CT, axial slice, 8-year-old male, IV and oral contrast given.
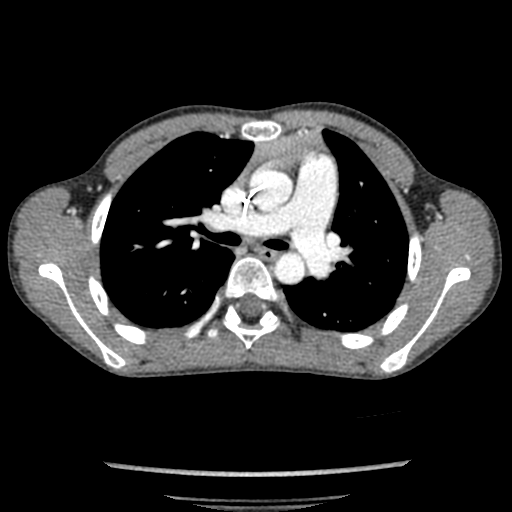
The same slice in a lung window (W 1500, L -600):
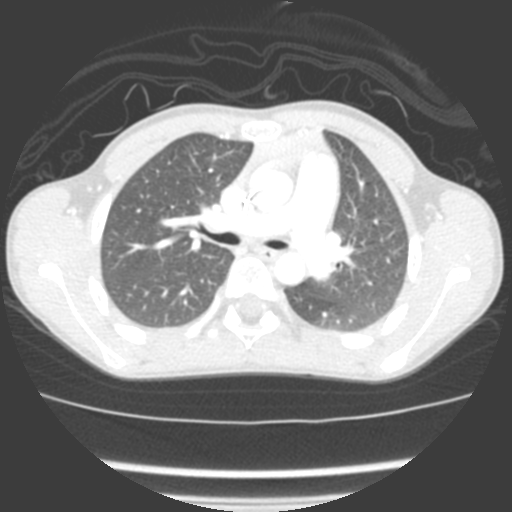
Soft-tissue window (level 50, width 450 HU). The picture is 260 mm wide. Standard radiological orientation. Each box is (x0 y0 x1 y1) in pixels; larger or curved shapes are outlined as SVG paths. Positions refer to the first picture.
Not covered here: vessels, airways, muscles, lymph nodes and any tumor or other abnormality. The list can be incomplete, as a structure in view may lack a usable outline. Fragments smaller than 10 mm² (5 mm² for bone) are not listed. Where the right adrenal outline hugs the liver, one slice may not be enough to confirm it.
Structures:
[{"structure": "right lung", "location": ["outline M194 132L212 134L222 140L249 142L251 153L234 179L219 193L216 202L202 204L194 215L164 217L160 221L173 230L185 227L191 239L190 250L196 252L202 241L211 242L226 248L233 259L223 282L202 313L180 325H143L119 309L104 285L100 258L102 234L110 207L129 178L171 142Z with a hole M166 237H173V243L156 250L153 245Z with a hole M131 243H142L145 247L130 253Z", "(208 232 239 245)"], "area": "47.7 cm²"},
{"structure": "spinal canal", "location": ["(239 294 261 318)"]},
{"structure": "thymus", "location": ["outline M303 133L316 135L321 139L323 145L320 148L310 146H297L268 155H263L257 159L253 156L254 152L264 144L287 136Z"], "area": "2.2 cm²"},
{"structure": "esophagus", "location": ["(260 249 274 262)"]},
{"structure": "left lung", "location": ["outline M326 130L350 140L373 165L391 193L407 233L405 274L393 304L373 322L353 330L322 327L306 321L291 307L284 292L286 287L308 278L325 282L343 264L351 269L355 266L350 256L354 247L348 242L344 244L341 235L332 227L340 199V170L336 156L324 137Z"], "area": "31.1 cm²"},
{"structure": "bones", "location": ["outline M45 263H52L59 268L62 273L65 290L76 311L91 332L106 347L117 354L125 362L123 365L115 367L106 363L102 351L95 340L85 330L73 314L64 291L56 282L40 275L38 269L42 264Z", "outline M91 278H93L101 286L106 295L107 313L105 314H103L98 309L91 296L89 289V280Z", "outline M108 196L109 207L105 217L103 228L97 241H92L91 228L93 217L99 205Z", "(115 324 144 344)", "(203 297 218 321)", "outline M229 307H232L237 314L240 320L237 325L240 328L248 330H260L263 327L260 323V320L267 312H271L277 318V325L271 331L264 333L255 339L247 348L244 341L229 329L224 323L226 320L225 316Z", "(226 257 277 299)", "(242 121 281 142)", "(343 334 371 348)", "outline M456 267L468 268L470 276L466 280H462L452 284L447 290L437 309L436 314L423 332L412 344L407 353L405 362L402 366L390 371L384 370L381 367V364L386 358L405 346L422 328L426 320L432 313L442 294L446 278L449 272Z", "(382 305 407 334)", "(408 237 421 279)"]},
{"structure": "skin surface", "location": ["outline M311 101L347 106L378 121L398 136L431 172L478 196L495 220L501 247L497 289L480 315L427 360L405 373L385 379L265 371L127 377L106 371L79 354L20 299L8 270L7 237L14 212L32 192L82 172L123 132L172 108L217 105L261 109Z"]}]